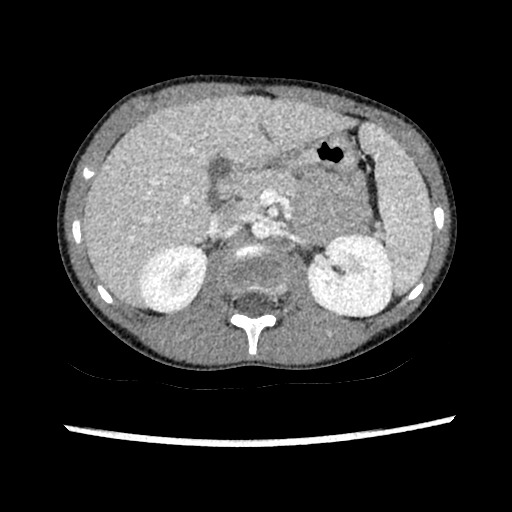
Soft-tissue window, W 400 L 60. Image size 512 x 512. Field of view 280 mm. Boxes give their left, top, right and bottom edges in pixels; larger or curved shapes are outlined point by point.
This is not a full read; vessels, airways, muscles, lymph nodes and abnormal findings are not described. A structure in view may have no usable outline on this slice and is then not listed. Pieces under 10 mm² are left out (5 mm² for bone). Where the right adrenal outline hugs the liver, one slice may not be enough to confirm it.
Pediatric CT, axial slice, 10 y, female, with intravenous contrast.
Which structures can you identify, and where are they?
- Liver: outline (240, 96) (274, 97) (310, 104) (354, 118) (358, 123) (312, 139) (259, 165) (246, 165) (225, 154) (211, 156) (205, 165) (208, 186) (204, 197) (209, 207) (205, 240) (172, 245) (152, 254) (142, 264) (137, 276) (136, 289) (143, 307) (123, 302) (98, 277) (84, 242) (83, 211) (97, 174) (120, 140) (150, 115) (189, 102)
- Right kidney: outline (181, 245) (198, 247) (206, 257) (206, 272) (201, 287) (193, 299) (181, 309) (169, 312) (151, 310) (145, 306) (139, 294) (140, 272) (148, 260) (156, 254)
- Gallbladder: outline (217, 155) (227, 156) (233, 159) (234, 163) (230, 172) (217, 185) (217, 191) (225, 199) (225, 205) (220, 209) (212, 211) (210, 204) (206, 198) (206, 192) (209, 187) (207, 165) (209, 160)
- Duodenum: outline (236, 162) (239, 162) (247, 167) (257, 167) (258, 170) (248, 176) (240, 184) (237, 193) (234, 197) (227, 199) (220, 192) (218, 187) (220, 183) (232, 172)
- Spinal canal: outline (254, 291) (263, 292) (272, 298) (275, 305) (273, 311) (257, 318) (250, 318) (246, 317) (236, 310) (234, 304) (235, 300) (247, 292)
- Pancreas: outline (264, 169) (279, 170) (289, 173) (295, 180) (295, 190) (291, 195) (287, 195) (272, 187) (264, 186) (259, 190) (257, 194) (257, 207) (246, 207) (240, 201) (240, 188) (248, 178)
- Stomach: outline (338, 132) (344, 132) (351, 137) (357, 154) (357, 161) (349, 170) (310, 169) (299, 172) (267, 164) (310, 142)
- Small intestine: outline (316, 170) (361, 173) (371, 214) (371, 225) (366, 233) (344, 232) (322, 245) (298, 233) (295, 223) (297, 182) (301, 174)
- Left kidney: outline (344, 234) (370, 236) (377, 239) (385, 249) (393, 286) (389, 301) (376, 313) (366, 316) (344, 315) (323, 307) (312, 296) (307, 277) (309, 265) (323, 255) (331, 241)
- Spleen: outline (366, 121) (380, 126) (409, 156) (422, 178) (430, 203) (432, 238) (429, 255) (417, 280) (400, 295) (395, 294) (385, 224) (379, 210) (374, 160) (360, 145) (359, 129)
- Skeleton: left=72, top=220, right=80, bottom=242; left=83, top=168, right=94, bottom=178; left=98, top=285, right=112, bottom=302; outline (234, 314) (245, 315) (249, 318) (258, 318) (263, 315) (272, 315) (275, 317) (276, 319) (272, 326) (264, 326) (261, 329) (257, 337) (256, 350) (254, 354) (251, 354) (249, 352) (249, 341) (246, 331) (242, 327) (237, 326) (231, 322) (231, 318); left=236, top=245, right=262, bottom=256; left=408, top=283, right=423, bottom=299; left=434, top=207, right=443, bottom=228
- Outer skin contour: outline (197, 74) (296, 78) (337, 86) (393, 108) (427, 135) (441, 157) (451, 185) (456, 218) (455, 245) (447, 272) (435, 295) (403, 330) (360, 355) (322, 368) (296, 370) (245, 366) (201, 371) (173, 367) (147, 357) (109, 331) (89, 310) (66, 273) (58, 243) (58, 204) (70, 163) (93, 126) (121, 98) (145, 86)